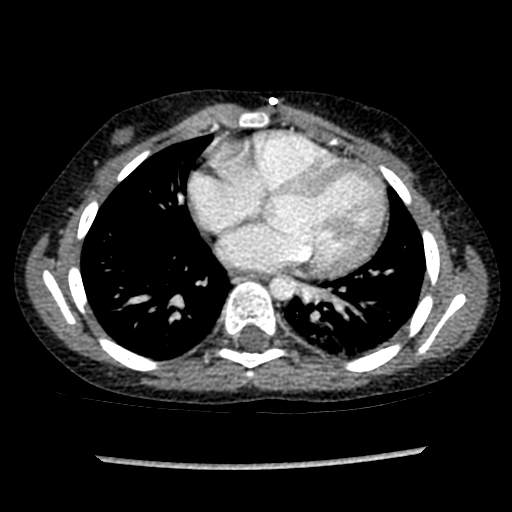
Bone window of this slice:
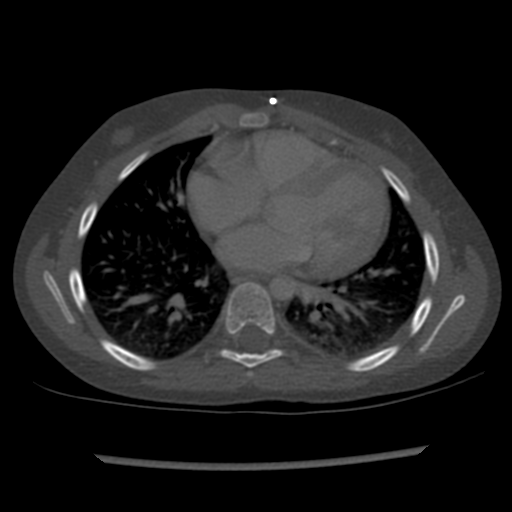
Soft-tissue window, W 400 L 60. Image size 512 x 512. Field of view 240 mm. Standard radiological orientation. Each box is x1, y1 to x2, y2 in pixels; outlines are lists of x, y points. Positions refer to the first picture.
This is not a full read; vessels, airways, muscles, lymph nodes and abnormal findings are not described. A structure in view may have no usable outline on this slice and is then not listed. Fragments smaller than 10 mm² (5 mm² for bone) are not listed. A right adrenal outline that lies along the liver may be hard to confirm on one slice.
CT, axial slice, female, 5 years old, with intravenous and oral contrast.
Anatomy:
[{"structure": "spinal canal", "location": ["x1=238 y1=327 x2=267 y2=351"]},
{"structure": "right lung", "location": ["outline [204, 136, 210, 138, 209, 142, 195, 158, 185, 181, 183, 183, 180, 178, 180, 170, 186, 160, 181, 159, 175, 179, 169, 181, 169, 191, 175, 205, 187, 212, 215, 260, 193, 284, 205, 292, 210, 283, 210, 272, 221, 270, 228, 286, 208, 331, 192, 345, 184, 345, 178, 353, 167, 357, 162, 354, 169, 344, 165, 342, 159, 346, 147, 337, 149, 332, 138, 332, 139, 319, 119, 335, 115, 333, 119, 321, 114, 321, 110, 330, 101, 323, 84, 285, 82, 251, 98, 212, 132, 172, 155, 154] with a hole [159, 199, 164, 202, 171, 199, 174, 205, 166, 211, 161, 210, 156, 205] with a hole [119, 285, 127, 288, 121, 298, 114, 300, 111, 297] with a hole [141, 291, 155, 296, 153, 300, 158, 310, 150, 317, 145, 315, 144, 304, 129, 306, 107, 316, 104, 314, 108, 307, 116, 307, 129, 295] with a hole [177, 291, 184, 295, 192, 319, 184, 319, 180, 331, 176, 324, 170, 337, 164, 340, 161, 335, 167, 328, 165, 302]"], "area": "38.1 cm²"},
{"structure": "left lung", "location": ["outline [390, 191, 401, 201, 421, 239, 425, 263, 415, 306, 395, 333, 375, 347, 354, 356, 328, 353, 296, 333, 285, 319, 283, 309, 297, 297, 304, 304, 313, 306, 309, 316, 315, 322, 321, 311, 329, 307, 344, 315, 347, 309, 355, 310, 354, 300, 362, 305, 377, 303, 375, 299, 361, 297, 361, 293, 351, 294, 348, 283, 350, 280, 363, 281, 366, 276, 370, 279, 396, 272, 392, 266, 364, 270, 388, 236, 392, 214]"], "area": "19.7 cm²"},
{"structure": "heart", "location": ["outline [260, 129, 298, 132, 338, 156, 370, 167, 382, 179, 389, 202, 387, 225, 369, 255, 350, 271, 336, 277, 310, 279, 225, 266, 200, 235, 183, 193, 192, 166, 220, 139, 237, 132]"], "area": "52.5 cm²"},
{"structure": "esophagus", "location": ["x1=230 y1=268 x2=263 y2=281"]},
{"structure": "right breast", "location": ["outline [201, 90, 211, 90, 219, 95, 161, 131, 115, 153, 89, 179, 76, 185, 68, 183, 69, 169, 75, 155, 109, 120, 167, 96]"], "area": "10.1 cm²"},
{"structure": "left breast", "location": ["outline [288, 92, 305, 92, 340, 98, 394, 118, 423, 146, 438, 164, 443, 175, 436, 178, 420, 176, 368, 137, 288, 103, 285, 99]"], "area": "9.2 cm²"},
{"structure": "bones", "location": ["outline [46, 270, 53, 277, 57, 284, 65, 304, 74, 319, 73, 323, 69, 323, 67, 321, 54, 296, 46, 285, 43, 278, 44, 271]", "x1=68 y1=269 x2=85 y2=311", "x1=78 y1=203 x2=97 y2=237", "outline [103, 340, 107, 340, 114, 343, 146, 359, 152, 363, 154, 367, 148, 370, 139, 370, 124, 365, 112, 357, 102, 347]", "outline [145, 151, 148, 153, 147, 155, 125, 177, 119, 179, 118, 176, 123, 168, 133, 159]", "outline [223, 349, 238, 353, 245, 352, 251, 354, 262, 354, 269, 350, 278, 349, 282, 351, 282, 354, 273, 359, 264, 361, 252, 367, 248, 367, 242, 363, 223, 357, 220, 354, 220, 352]", "x1=225 y1=282 x2=275 y2=334", "x1=240 y1=112 x2=267 y2=126", "outline [390, 346, 397, 346, 398, 349, 391, 358, 381, 365, 367, 371, 352, 371, 348, 368, 357, 360, 372, 354, 378, 350]", "x1=381 y1=167 x2=410 y2=202", "outline [426, 297, 430, 298, 432, 301, 430, 311, 421, 327, 416, 333, 412, 335, 411, 322, 413, 315, 419, 304]", "outline [458, 294, 463, 294, 465, 297, 465, 301, 443, 323, 434, 336, 428, 348, 423, 353, 420, 353, 419, 349, 430, 336, 446, 312, 452, 300]", "x1=423 y1=232 x2=439 y2=282"]},
{"structure": "skin surface", "location": ["outline [196, 89, 305, 90, 332, 94, 386, 112, 417, 137, 478, 219, 493, 250, 499, 273, 500, 299, 495, 320, 483, 343, 461, 368, 418, 389, 356, 401, 194, 405, 137, 399, 102, 390, 74, 374, 43, 345, 20, 309, 14, 286, 16, 252, 31, 213, 71, 158, 106, 121, 142, 102]"]}]